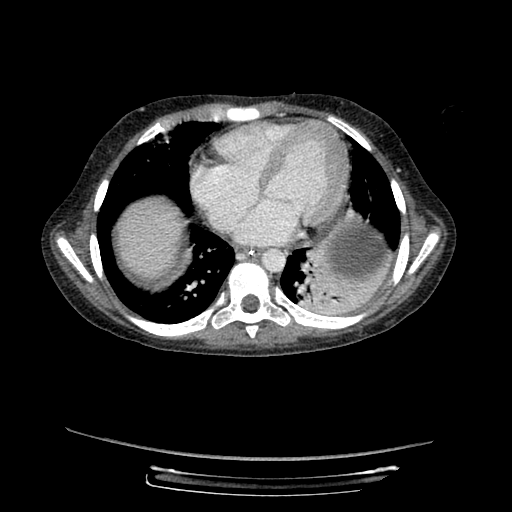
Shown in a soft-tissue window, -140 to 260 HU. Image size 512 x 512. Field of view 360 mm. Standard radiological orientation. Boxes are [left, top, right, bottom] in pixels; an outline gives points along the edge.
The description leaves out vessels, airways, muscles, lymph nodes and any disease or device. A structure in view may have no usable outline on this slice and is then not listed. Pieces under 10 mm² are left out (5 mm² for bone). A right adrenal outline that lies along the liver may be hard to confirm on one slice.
Axial CT image, boy, 12 years old.
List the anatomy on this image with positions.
Right lung: outline 186,122 212,122 216,125 188,156 190,211 184,211 166,193 147,193 122,208 109,232 118,270 134,287 151,295 168,290 190,267 195,245 191,239 192,226 211,232 233,250 233,263 211,302 183,321 163,323 134,311 116,294 102,264 97,220 110,182 125,157 143,144 168,144 175,129 with a hole 194,279 205,282 199,283 190,293 185,292 185,285
Liver: outline 154,195 166,197 178,208 182,224 173,265 159,277 144,278 129,272 122,264 118,254 116,230 118,220 128,205 140,198
Heart: outline 277,118 320,119 339,131 349,157 348,180 339,209 330,223 305,243 258,246 225,239 205,222 194,203 190,188 192,155 203,142 226,128
Spinal canal: [242, 295, 259, 310]
Esophagus: [244, 248, 260, 262]
Left lung: outline 299,249 302,249 304,251 304,259 299,265 299,268 303,274 303,278 294,283 293,285 295,288 295,299 292,300 285,294 282,289 280,284 280,278 288,257 295,250; outline 353,142 364,148 375,159 387,177 400,218 399,239 395,247 392,247 384,234 353,206 349,192
Bones: outline 60,238 66,240 69,244 77,258 92,278 91,281 87,280 80,273 80,271 61,250 57,242; outline 93,235 97,241 98,246 99,258 101,263 101,276 99,276 94,269 90,254 89,244 90,238; outline 105,180 107,182 105,194 99,207 95,209 94,200 98,188; outline 208,310 212,311 207,319 205,326 202,329 198,329 193,332 176,336 162,336 149,332 139,326 132,319 156,324 173,325 190,320; outline 157,123 159,123 164,130 159,131 147,140 138,143 139,139; outline 241,263 255,264 264,271 267,276 269,300 278,311 283,314 286,313 290,318 290,321 286,325 283,326 267,318 250,323 236,319 218,328 212,325 212,318 216,313 230,304 229,277 234,267 with a hole 248,293 253,293 260,301 260,307 254,313 246,313 240,307 241,299; [218, 293, 224, 304]; [227, 108, 259, 120]; [246, 326, 257, 337]; outline 276,288 292,303 304,309 307,309 308,311 313,313 334,317 360,317 354,323 341,328 318,328 313,326 305,326 298,323 287,308 282,304 278,303 276,300; outline 328,118 334,118 339,120 355,130 368,143 370,148 368,149 364,147 353,137 331,122; outline 392,181 394,181 398,185 402,193 405,203 405,211 402,211 397,205 392,190; outline 405,236 407,236 408,238 409,245 408,258 401,277 397,282 395,282 393,272 401,242; outline 432,233 434,233 438,237 436,242 426,256 419,263 418,266 412,272 410,272 410,267 419,255 424,242 427,237
Skin surface: outline 194,94 327,94 352,101 384,120 449,212 455,227 453,253 439,283 426,301 394,326 360,341 330,349 264,357 157,349 110,333 85,319 67,301 48,270 42,253 44,226 76,183 97,143 114,124 129,112 151,102